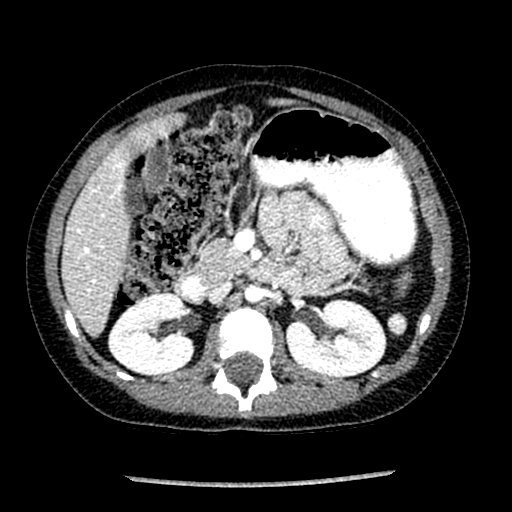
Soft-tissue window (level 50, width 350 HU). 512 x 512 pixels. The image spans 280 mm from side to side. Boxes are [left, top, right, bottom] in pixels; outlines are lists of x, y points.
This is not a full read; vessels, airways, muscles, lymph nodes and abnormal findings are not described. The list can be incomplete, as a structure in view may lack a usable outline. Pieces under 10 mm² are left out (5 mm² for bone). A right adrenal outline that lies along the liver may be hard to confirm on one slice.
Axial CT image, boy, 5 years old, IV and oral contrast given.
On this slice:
[{"structure": "liver", "location": ["outline 174,112 185,115 180,127 137,154 125,168 122,195 129,226 127,252 107,320 101,333 94,337 78,321 64,291 61,258 68,218 84,186 110,151 138,127", "[267, 98, 299, 105]"]},
{"structure": "right kidney", "location": ["outline 157,293 170,293 182,301 183,313 177,319 165,322 163,330 166,336 173,333 190,338 193,341 193,353 190,360 179,369 160,374 141,374 129,369 114,357 109,348 109,334 124,311 136,302"]},
{"structure": "large bowel", "location": ["outline 232,105 248,107 252,122 241,136 240,158 212,223 167,289 144,295 128,305 118,305 116,293 130,244 138,232 140,220 158,200 159,190 168,173 170,155 187,131 205,124 218,110", "[394, 266, 412, 300]"]},
{"structure": "small bowel", "location": ["outline 175,132 178,133 178,136 168,152 164,175 155,189 153,197 137,212 134,209 131,195 131,175 133,168 138,159 145,152", "outline 291,190 307,191 326,209 347,251 363,266 361,277 352,277 315,293 304,292 298,269 293,263 298,244 292,239 284,248 273,250 256,224 265,194"]},
{"structure": "duodenum", "location": ["[173, 271, 219, 304]", "[246, 261, 298, 290]"]},
{"structure": "pancreas", "location": ["[200, 239, 251, 275]"]},
{"structure": "vertebral canal", "location": ["[228, 354, 261, 381]"]},
{"structure": "stomach", "location": ["outline 291,108 315,108 352,118 382,134 395,148 407,172 417,217 416,242 405,259 376,265 358,257 344,241 328,208 304,185 268,192 253,191 251,150 256,133 269,118"]},
{"structure": "left kidney", "location": ["outline 336,299 346,299 363,306 375,317 384,332 383,355 374,366 361,373 331,376 310,371 297,363 289,351 286,331 294,322 304,322 318,337 326,336 334,330 326,321 323,309 327,303"]},
{"structure": "bone", "location": ["[65, 310, 78, 336]", "[117, 372, 132, 380]", "outline 244,308 256,310 267,320 271,328 273,347 269,357 269,369 276,387 266,394 259,393 255,396 250,409 240,410 238,399 231,394 218,393 212,384 218,372 222,370 226,380 239,390 240,397 244,400 248,396 250,388 260,380 265,366 263,360 249,350 238,350 225,358 220,355 220,349 223,347 220,327 224,318 231,312", "[420, 314, 429, 332]"]},
{"structure": "body surface (skin)", "location": ["outline 211,64 303,66 353,82 390,104 416,128 445,175 467,231 470,258 467,304 459,335 446,361 427,387 399,411 362,426 307,433 202,433 135,425 116,421 92,408 68,384 48,355 32,317 26,288 28,232 46,186 89,128 118,102 164,77"]}]